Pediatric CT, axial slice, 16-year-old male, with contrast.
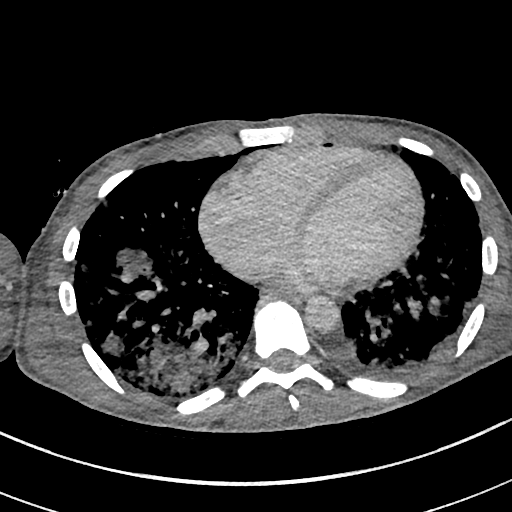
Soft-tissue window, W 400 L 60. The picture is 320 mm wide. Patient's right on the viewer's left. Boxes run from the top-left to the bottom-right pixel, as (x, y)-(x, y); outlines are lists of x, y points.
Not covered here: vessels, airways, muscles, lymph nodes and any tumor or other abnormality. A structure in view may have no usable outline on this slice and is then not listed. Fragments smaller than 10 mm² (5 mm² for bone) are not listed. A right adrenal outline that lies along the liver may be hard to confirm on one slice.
Outlined structures:
The spinal canal is at outline (281, 349) (289, 350) (293, 354) (295, 359) (295, 364) (293, 368) (288, 371) (278, 371) (274, 369) (271, 364) (271, 356). Right lung: outline (234, 155) (237, 157) (235, 162) (211, 183) (201, 199) (197, 210) (197, 232) (203, 248) (215, 264) (257, 291) (247, 337) (242, 342) (232, 331) (214, 325) (217, 312) (200, 307) (193, 312) (188, 324) (179, 323) (173, 339) (164, 339) (162, 326) (152, 323) (150, 331) (137, 345) (140, 352) (134, 361) (111, 369) (92, 346) (86, 331) (89, 323) (84, 323) (80, 317) (76, 301) (76, 253) (84, 225) (99, 206) (107, 205) (107, 196) (137, 170) (170, 161) (192, 162) with a hole (125, 246) (147, 252) (153, 260) (155, 272) (168, 289) (166, 292) (144, 302) (138, 300) (134, 293) (140, 289) (153, 289) (153, 283) (141, 276) (125, 284) (116, 276) (121, 269) (115, 265) (115, 254) with a hole (126, 306) (127, 318) (118, 321) (117, 314) with a hole (166, 307) (172, 311) (161, 316) (160, 312) with a hole (136, 319) (143, 319) (145, 323) (134, 329) (131, 324) with a hole (111, 330) (124, 339) (125, 352) (118, 358) (102, 354) (100, 350) (99, 345). The left lung is at outline (404, 149) (441, 163) (457, 177) (473, 203) (481, 233) (481, 279) (476, 295) (464, 305) (462, 318) (455, 330) (436, 344) (425, 358) (406, 359) (400, 363) (377, 358) (363, 362) (358, 356) (355, 341) (344, 331) (342, 308) (349, 302) (354, 303) (359, 294) (390, 286) (397, 276) (404, 275) (408, 261) (419, 253) (424, 237) (425, 200) (418, 179) (400, 155) with a hole (433, 297) (440, 301) (435, 312) (430, 308) with a hole (410, 298) (423, 306) (416, 318) (407, 306) with a hole (367, 313) (378, 317) (389, 330) (386, 338) (376, 343) (370, 340). Heart: outline (288, 146) (366, 147) (400, 158) (415, 176) (423, 200) (419, 235) (409, 254) (373, 283) (341, 293) (263, 285) (242, 279) (223, 267) (210, 254) (200, 235) (199, 214) (206, 195) (248, 154). Esophagus: outline (278, 290) (290, 290) (302, 294) (304, 297) (302, 305) (298, 307) (281, 298) (272, 299) (269, 294) (271, 292). The bones are at outline (63, 281) (68, 282) (71, 285) (75, 296) (76, 308) (73, 312) (69, 314) (66, 314) (63, 310) (58, 295) (60, 284); outline (73, 227) (79, 233) (79, 240) (73, 258) (70, 260) (66, 260) (62, 252) (63, 245) (68, 233); outline (85, 343) (90, 346) (112, 373) (118, 385) (123, 390) (122, 393) (110, 387) (92, 369) (82, 349) (82, 345); outline (124, 170) (131, 170) (131, 172) (105, 195) (100, 197) (98, 193) (102, 185) (111, 176); outline (212, 388) (218, 388) (223, 392) (223, 397) (215, 403) (200, 411) (190, 414) (183, 414) (177, 409) (177, 407) (182, 402) (198, 396); outline (305, 363) (308, 363) (317, 372) (331, 381) (332, 386) (329, 390) (325, 389) (314, 379) (310, 377) (303, 377) (296, 380) (288, 388) (284, 388) (279, 384) (273, 382) (262, 382) (250, 390) (243, 397) (238, 392) (243, 383) (262, 367) (266, 367) (276, 373) (287, 373) (293, 371) (297, 367); outline (282, 126) (288, 126) (293, 130) (293, 133) (290, 137) (291, 141) (288, 141) (286, 139) (279, 143) (245, 145) (240, 134) (241, 131) (245, 129) (259, 129); outline (277, 301) (288, 304) (297, 312) (301, 319) (309, 345) (307, 351) (301, 355) (286, 347) (280, 347) (266, 358) (260, 356) (256, 351) (255, 317) (267, 304); (289, 395)-(298, 409); outline (355, 378) (365, 378) (378, 382) (400, 383) (403, 384) (406, 387) (406, 389) (399, 395) (390, 398) (378, 398) (353, 389) (348, 384) (348, 382); outline (401, 138) (407, 138) (420, 142) (426, 145) (432, 151) (432, 153) (424, 154) (414, 151) (402, 145) (399, 142); outline (480, 304) (483, 306) (484, 310) (482, 322) (476, 334) (465, 349) (459, 355) (456, 355) (459, 337) (472, 312); outline (463, 173) (466, 173) (470, 176) (477, 184) (480, 191) (480, 198) (478, 200) (472, 199) (463, 187) (461, 182) (461, 175); outline (488, 237) (491, 237) (493, 239) (497, 248) (497, 263) (494, 271) (491, 274) (486, 273) (482, 266) (482, 246) (484, 240). Skin surface at outline (321, 112) (386, 116) (423, 124) (453, 139) (483, 168) (511, 212) (509, 358) (420, 401) (382, 415) (275, 433) (196, 433) (131, 423) (89, 409) (44, 387) (29, 378) (13, 361) (1, 359) (1, 235) (20, 249) (30, 246) (61, 193) (92, 163) (130, 142) (191, 124) (215, 120) (265, 120).